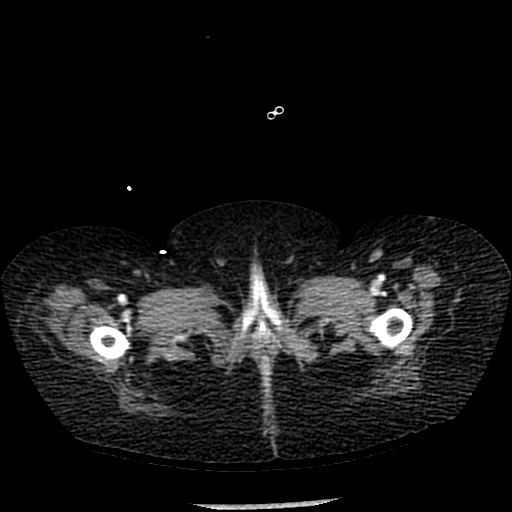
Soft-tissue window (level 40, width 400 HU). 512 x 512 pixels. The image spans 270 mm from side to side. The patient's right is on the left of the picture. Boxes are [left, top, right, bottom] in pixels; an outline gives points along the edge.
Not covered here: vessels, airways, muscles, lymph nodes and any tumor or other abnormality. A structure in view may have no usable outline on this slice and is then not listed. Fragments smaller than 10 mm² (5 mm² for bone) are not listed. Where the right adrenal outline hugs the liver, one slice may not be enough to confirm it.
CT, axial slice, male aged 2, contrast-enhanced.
On this slice:
| Structure | Location |
|---|---|
| Right proximal femur | [89, 326, 129, 357] |
| Left proximal femur | [372, 308, 411, 347] |
| Skin surface | outline 242,200 272,200 313,210 340,230 337,244 340,249 350,245 356,230 365,223 402,214 451,219 485,237 510,265 510,299 489,359 458,411 428,429 369,449 314,459 258,464 220,465 162,459 93,445 73,434 46,402 22,359 1,299 1,271 34,240 75,226 128,230 148,240 156,252 164,251 170,232 188,216 |